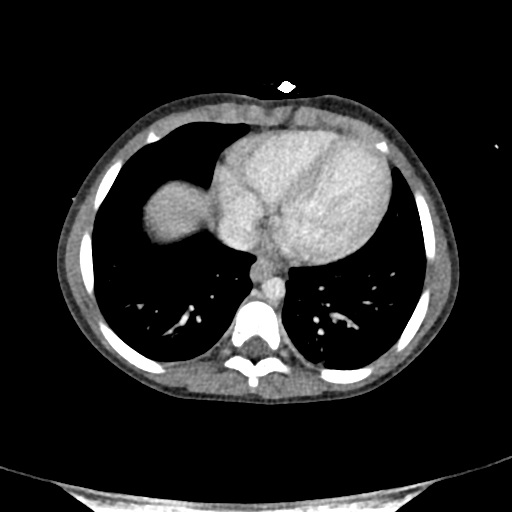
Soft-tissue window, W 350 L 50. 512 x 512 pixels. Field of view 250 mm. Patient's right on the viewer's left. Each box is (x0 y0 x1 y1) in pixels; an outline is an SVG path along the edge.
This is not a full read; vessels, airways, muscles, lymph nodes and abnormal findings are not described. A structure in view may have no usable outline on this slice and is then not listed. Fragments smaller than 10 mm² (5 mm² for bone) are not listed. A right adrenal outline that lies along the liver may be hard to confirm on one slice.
CT, axial slice, male, 3 years old, contrast given.
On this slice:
| Organ or tissue | Where |
|---|---|
| Spinal canal | (241 336 270 357) |
| Right lung | outline M196 121L243 123L249 129L221 152L206 188L171 181L158 189L144 208L145 224L159 241L175 240L204 228L225 245L252 254L255 257L249 271L252 287L229 327L206 352L184 361H157L123 341L98 307L92 261L93 224L101 203L125 162L140 148L174 128Z; (155 217 166 228) |
| Left lung | outline M394 170L399 172L411 193L423 240L425 267L413 310L397 338L367 363L341 367L336 360L326 358L322 345L319 346V357L310 359L297 347L282 319L290 271L293 268L338 266L366 248L390 207L394 195Z with a hole M319 299L330 301L333 310L352 315L362 328L356 332L347 330L343 324L335 326L327 317V310L316 302Z with a hole M362 299L374 300L380 309L376 312L371 306H363L360 303Z with a hole M314 314L320 317L326 330L317 342L313 339L314 326L311 322Z |
| Heart | outline M284 129L342 133L365 142L384 157L390 176L387 205L370 237L355 251L324 263L290 264L232 246L219 237L213 179L223 153L254 132Z |
| Esophagus | (250 258 274 281) |
| Liver | outline M174 182L185 184L210 196L213 201V209L187 233L169 238L159 237L149 227L146 218V205L155 193Z |
| Skeleton | (80 236 93 289); (96 164 119 204); outline M102 326L108 328L130 348L157 364L161 370L159 372L147 371L128 361L116 351L106 339L101 329Z; (148 134 157 141); outline M234 357L243 358L253 364H256L261 360L267 358H275L285 367V369L283 371H270L261 375L257 379V382L254 385H252L243 373L227 365V362Z; (232 302 279 348); (322 369 369 383); (378 143 385 149); outline M424 295L427 296V308L423 319L411 339L405 346L401 348L399 347V343L402 334L420 299Z; outline M418 197H421L424 200L433 227L434 250L431 256L427 253L424 242V234L422 230V224L417 204Z |
| Outer skin contour | outline M212 92L245 94L265 101L330 94L358 102L380 114L407 141L437 187L457 246L459 281L455 300L445 322L429 344L378 387L344 399L281 405L185 399L153 389L125 373L88 340L74 320L60 287L56 256L64 221L84 179L100 157L139 118L173 100Z |